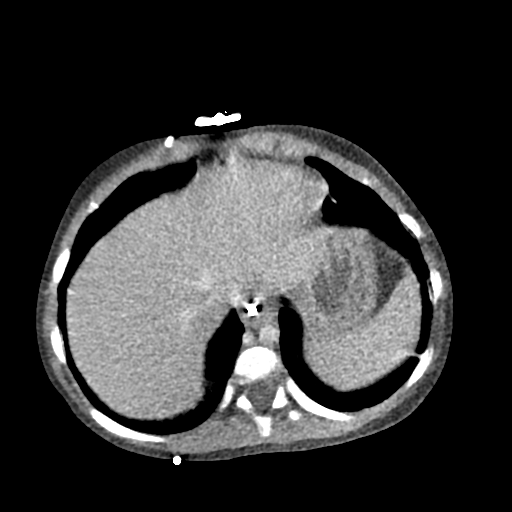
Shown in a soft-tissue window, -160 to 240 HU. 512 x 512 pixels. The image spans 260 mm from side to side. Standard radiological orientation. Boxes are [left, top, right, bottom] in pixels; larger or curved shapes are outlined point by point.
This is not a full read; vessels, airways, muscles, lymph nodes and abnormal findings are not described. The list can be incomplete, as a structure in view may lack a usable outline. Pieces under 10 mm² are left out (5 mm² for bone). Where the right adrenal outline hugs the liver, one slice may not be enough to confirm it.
Axial CT image, boy, 3 years old, contrast given.
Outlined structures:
- Right lung: outline 187,163 195,166 195,172 185,184 163,192 127,213 88,250 65,289 64,330 59,319 59,286 74,241 84,221 129,177 140,172; outline 231,313 241,324 241,343 233,369 215,408 203,421 189,429 156,433 134,429 117,421 87,397 72,369 73,365 95,396 115,414 141,422 171,420 193,410 204,398 209,385 206,374 208,345 215,332
- Liver: outline 242,159 281,162 301,168 313,176 319,189 317,217 324,229 319,253 297,285 277,290 254,284 232,301 204,344 201,392 196,403 178,413 156,418 120,413 100,397 74,360 66,315 68,292 74,276 96,244 130,214 150,202 180,192 202,172 214,166
- Esophagus: [234, 286, 275, 328]
- Spinal canal: [247, 379, 275, 411]
- Left lung: outline 283,308 293,313 298,321 298,338 294,355 297,363 310,374 315,383 333,392 343,394 370,388 388,378 408,361 413,359 415,364 407,378 394,391 372,405 349,411 327,407 313,399 300,387 284,362 280,345 279,319; outline 311,159 326,162 352,180 366,186 379,197 416,242 426,269 422,280 414,270 411,259 371,228 350,222 333,221 327,217 326,205 336,204 337,200 332,194 330,183 310,162; [419, 290, 429, 348]
- Stomach: outline 333,227 357,227 368,232 377,265 377,305 372,315 358,328 326,343 315,344 305,338 295,291 315,265 326,235
- Spleen: outline 408,267 415,277 420,297 420,327 413,350 392,369 361,387 341,390 324,381 307,363 303,344 328,344 369,323 390,300
- Bones: [51, 327, 65, 361]; [53, 249, 69, 282]; outline 92,410 96,410 117,424 134,432 148,436 158,437 162,440 139,440 121,436 108,430 101,425 92,416; [223, 386, 232, 406]; [236, 346, 277, 379]; [237, 396, 251, 410]; [255, 416, 270, 435]; [272, 387, 286, 407]; outline 290,379 299,390 312,401 329,410 350,416 350,418 348,420 334,420 307,410 297,401 288,389 287,382; [290, 412, 298, 419]; [400, 214, 420, 236]; [408, 351, 431, 385]; [430, 271, 441, 300]
- Skin surface: outline 219,117 244,124 302,124 349,140 391,175 432,229 451,278 451,341 435,384 420,404 397,423 364,437 314,449 222,460 173,461 135,453 107,441 77,417 50,381 36,339 36,301 50,246 74,192 86,175 112,153 150,138 188,132 206,120